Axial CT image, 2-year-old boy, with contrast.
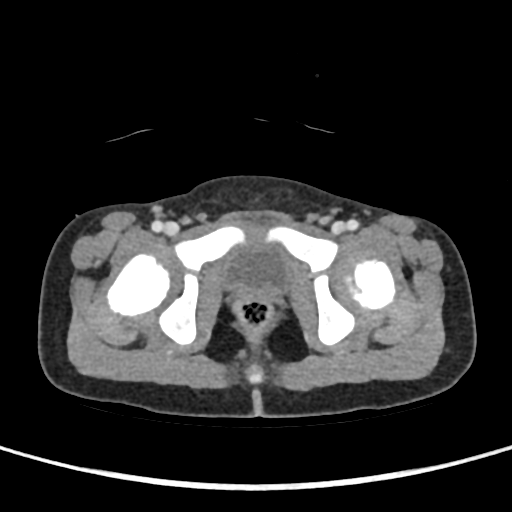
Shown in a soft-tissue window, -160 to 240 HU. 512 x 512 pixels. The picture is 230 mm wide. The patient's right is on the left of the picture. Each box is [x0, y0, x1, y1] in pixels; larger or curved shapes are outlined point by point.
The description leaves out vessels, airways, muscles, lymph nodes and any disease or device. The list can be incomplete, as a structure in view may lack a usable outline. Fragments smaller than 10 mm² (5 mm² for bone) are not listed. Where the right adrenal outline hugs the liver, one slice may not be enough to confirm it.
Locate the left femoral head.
Outline 373,259 380,260 387,266 394,287 391,301 376,308 364,306 355,299 345,281 346,276 351,278 354,277 355,267 357,264; about 3.6 cm² on this slice.
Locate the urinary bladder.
Outline 250,242 271,244 284,252 290,267 289,287 284,293 257,289 228,291 223,287 222,271 227,257 237,247; about 6.0 cm² on this slice.
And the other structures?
- Rectum: outline 247,296 258,296 264,298 270,303 272,308 271,318 255,343 252,342 247,336 233,310 234,303 238,299; about 2.6 cm² on this slice
- Right proximal femur: outline 139,255 152,256 156,264 167,272 169,283 163,298 155,307 138,314 126,315 115,311 111,307 107,294 124,267 134,257; about 5.4 cm² on this slice
- Other bones: outline 187,274 195,276 197,281 197,298 194,314 196,333 191,342 187,344 180,344 164,332 161,328 159,319 162,313 183,294 185,283 184,277; outline 224,227 238,228 243,234 243,239 234,243 221,256 213,260 205,261 198,270 184,265 176,253 175,247 178,244 200,238; outline 280,227 289,228 307,236 327,240 335,244 337,246 337,250 330,264 324,269 313,272 307,262 291,253 280,240 268,238 271,230; outline 321,275 327,276 327,286 332,298 350,313 354,319 352,329 340,340 330,345 321,341 318,335 319,314 314,281
- Outer skin contour: outline 235,175 273,176 302,182 346,198 422,218 440,228 459,252 473,301 476,343 473,358 463,375 441,393 406,405 279,420 164,415 84,399 58,388 47,377 40,362 37,322 46,262 64,228 77,216 95,208 157,200 209,180